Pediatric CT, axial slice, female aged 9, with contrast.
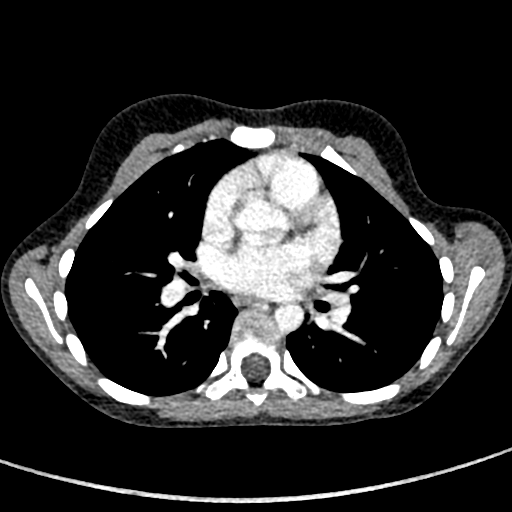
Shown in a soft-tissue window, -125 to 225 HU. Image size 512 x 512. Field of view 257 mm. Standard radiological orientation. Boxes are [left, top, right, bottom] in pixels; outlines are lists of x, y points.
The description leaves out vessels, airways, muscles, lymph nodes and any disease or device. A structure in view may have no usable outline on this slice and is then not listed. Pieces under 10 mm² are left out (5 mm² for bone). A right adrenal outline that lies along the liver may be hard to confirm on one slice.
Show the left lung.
Outline 312,157 320,158 364,182 413,229 427,245 439,267 441,306 427,342 400,375 372,389 340,391 313,381 298,366 286,344 290,336 303,335 311,343 309,348 313,351 317,339 313,330 316,329 320,334 342,336 362,348 368,346 378,354 376,347 346,326 354,308 353,298 362,289 356,279 362,275 370,249 367,247 363,251 354,269 331,270 346,241 342,232 342,216 326,179 311,161; 44.5 cm².
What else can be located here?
Spinal canal: outline 251,353 259,353 264,355 269,360 270,363 270,372 268,376 257,383 248,380 242,374 241,371 241,362 243,358
Right lung: outline 215,140 224,140 240,148 243,154 209,188 192,256 185,257 178,249 169,249 165,255 173,270 170,279 157,289 157,300 153,306 176,310 164,322 156,322 158,329 138,329 133,333 136,336 156,336 151,350 159,352 166,364 169,334 187,318 199,320 204,300 207,299 217,309 213,293 222,294 235,309 235,314 227,342 204,379 192,387 172,393 143,393 109,377 90,356 68,309 68,275 88,233 133,184 163,160 with a hole 204,159 205,165 194,176 188,189 185,186 187,178 with a hole 136,266 144,271 157,271 160,276 153,280 120,275 with a hole 202,317 212,319 206,332 201,327; 61.7 cm²
Heart: outline 275,149 292,152 317,173 337,214 340,245 334,257 319,272 274,293 255,296 232,290 215,280 205,257 202,226 207,202 216,184 244,162; 39.1 cm²
Esophagus: [231, 293, 264, 307]
Bones: outline 28,278 31,279 37,288 46,306 52,325 62,339 61,343 59,343 51,334 40,307 35,300 27,293 25,289 25,282; [53, 291, 66, 319]; [58, 249, 74, 277]; [66, 334, 85, 365]; outline 108,200 111,200 109,206 101,216 90,227 87,228 86,222 88,218 103,203; outline 103,378 128,390 146,396 148,402 146,404 131,404 117,400 106,392 99,384 98,381; outline 247,334 267,347 273,346 274,351 279,356 279,369 305,389 303,396 294,399 281,387 267,389 264,383 271,372 270,361 265,355 257,351 252,351 241,359 240,372 246,381 246,388 232,388 217,399 212,399 206,395 208,387 221,379 231,369 231,355 235,346 245,340; [212, 353, 227, 375]; outline 242,126 254,129 267,128 274,134 273,141 270,144 263,147 247,147 239,145 231,139 231,135 236,128; [247, 393, 266, 405]; outline 286,351 289,353 292,361 300,372 317,387 318,391 316,393 301,379 288,373 284,369 284,353; outline 327,146 329,146 347,163 355,173 352,173 336,163 323,157 321,153; outline 394,384 399,387 397,392 390,398 376,402 356,404 347,401 343,395 376,390; [410, 218, 434, 244]; [420, 337, 440, 368]; [440, 257, 453, 282]; [442, 293, 454, 321]; outline 476,266 480,267 484,271 484,276 473,291 456,336 453,341 449,344 447,342 447,339 458,322 460,312 462,310 463,300 468,287 469,277 472,269
Skin surface: outline 175,93 193,94 251,108 315,99 341,100 369,108 384,117 397,131 415,176 430,197 443,204 484,212 510,231 510,297 483,336 425,401 399,415 340,425 148,427 120,421 88,404 57,378 28,347 1,309 1,263 73,193 100,132 115,115 141,100